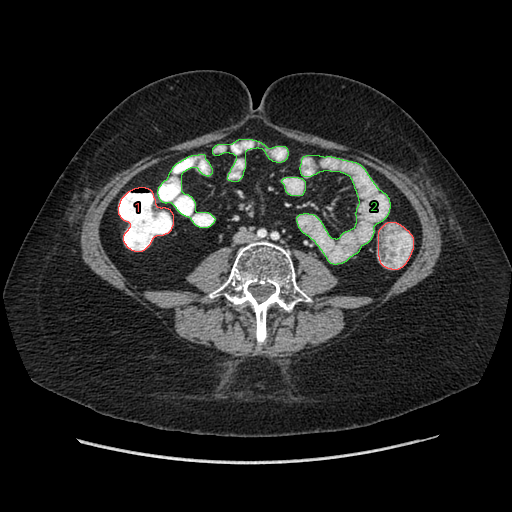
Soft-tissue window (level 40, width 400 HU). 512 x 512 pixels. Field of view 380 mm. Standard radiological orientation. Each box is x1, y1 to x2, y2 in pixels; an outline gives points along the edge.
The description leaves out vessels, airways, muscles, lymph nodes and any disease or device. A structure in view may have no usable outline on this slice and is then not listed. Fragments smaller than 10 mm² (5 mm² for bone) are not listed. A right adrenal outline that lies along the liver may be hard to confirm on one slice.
Transverse CT slice, 13 y, girl, with intravenous and oral contrast.
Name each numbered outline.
1: large bowel
2: small bowel
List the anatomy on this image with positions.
Large bowel: x1=118 y1=187 x2=173 y2=251; x1=378 y1=222 x2=413 y2=269
Small bowel: outline [198, 154, 205, 155, 205, 158, 212, 168, 212, 173, 207, 176, 202, 174, 196, 167, 187, 169, 181, 175, 181, 190, 192, 197, 197, 212, 208, 212, 215, 218, 214, 222, 208, 227, 199, 227, 195, 225, 189, 217, 181, 214, 170, 202, 162, 202, 157, 194, 158, 187, 167, 178, 169, 172, 176, 163, 188, 156]; outline [238, 139, 256, 140, 261, 142, 268, 148, 275, 146, 285, 146, 288, 151, 287, 158, 284, 161, 276, 162, 269, 159, 261, 148, 257, 147, 248, 149, 245, 152, 245, 168, 242, 177, 238, 181, 228, 180, 227, 176, 236, 159, 236, 156, 228, 152, 214, 155, 212, 153, 212, 148, 217, 144, 231, 144]; x1=281 y1=177 x2=305 y2=195; outline [306, 155, 331, 156, 360, 164, 376, 186, 389, 198, 389, 212, 373, 227, 371, 239, 342, 263, 330, 263, 315, 242, 300, 230, 296, 217, 303, 213, 315, 215, 328, 234, 336, 239, 354, 227, 358, 197, 352, 180, 342, 172, 324, 170, 311, 176, 301, 175, 299, 167, 302, 157]
Bone: outline [262, 241, 280, 248, 288, 255, 293, 268, 295, 285, 312, 301, 310, 303, 299, 301, 290, 309, 285, 309, 277, 302, 269, 304, 265, 310, 265, 337, 259, 341, 256, 335, 256, 312, 249, 300, 236, 304, 224, 294, 213, 298, 210, 294, 227, 282, 238, 254, 249, 243] with a hole [252, 282, 261, 285, 270, 282, 276, 287, 276, 291, 264, 302, 258, 304, 247, 290]
Body surface (skin): outline [194, 70, 231, 74, 255, 98, 259, 98, 277, 80, 291, 74, 317, 72, 342, 76, 384, 94, 419, 125, 479, 204, 511, 264, 510, 292, 499, 332, 481, 375, 470, 388, 402, 417, 360, 429, 244, 439, 166, 431, 116, 419, 48, 391, 35, 382, 18, 349, 3, 295, 10, 270, 28, 231, 76, 152, 117, 105, 152, 82]